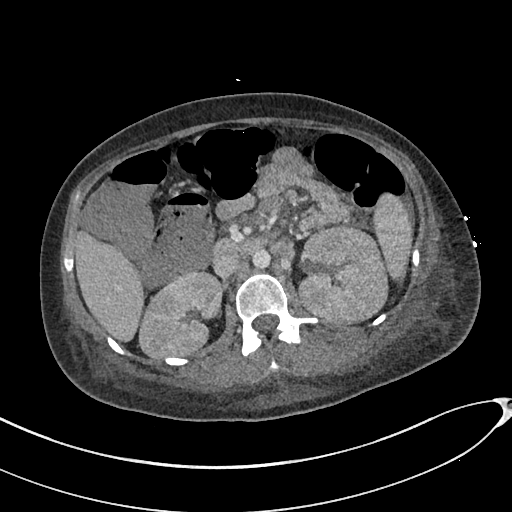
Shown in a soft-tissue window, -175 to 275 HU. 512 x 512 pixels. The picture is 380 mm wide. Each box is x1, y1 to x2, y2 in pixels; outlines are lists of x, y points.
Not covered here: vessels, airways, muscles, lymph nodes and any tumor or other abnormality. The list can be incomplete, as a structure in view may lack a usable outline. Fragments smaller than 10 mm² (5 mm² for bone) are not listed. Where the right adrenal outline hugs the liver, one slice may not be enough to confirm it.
Transverse CT slice, female aged 15, contrast given.
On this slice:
[{"structure": "vertebral canal", "location": ["x1=252 y1=313 x2=278 y2=332"]},
{"structure": "liver", "location": ["outline [78, 230, 113, 248, 136, 267, 143, 289, 143, 301, 135, 331, 126, 342, 111, 335, 95, 318, 84, 300, 76, 274, 75, 246]"]},
{"structure": "spleen", "location": ["x1=374 y1=194 x2=413 y2=279"]},
{"structure": "duodenum", "location": ["x1=213 y1=234 x2=268 y2=259"]},
{"structure": "small bowel", "location": ["outline [285, 145, 296, 147, 311, 170, 348, 204, 353, 217, 327, 224, 306, 234, 299, 233, 296, 229, 298, 220, 303, 211, 315, 201, 305, 187, 294, 185, 292, 188, 296, 194, 256, 223, 218, 220, 214, 214, 216, 203, 237, 201, 250, 194, 260, 178, 261, 165, 270, 161, 276, 148]"]},
{"structure": "large bowel", "location": ["outline [233, 125, 270, 128, 275, 131, 277, 142, 259, 162, 258, 178, 253, 188, 233, 200, 214, 196, 191, 180, 176, 161, 171, 163, 166, 178, 151, 200, 153, 218, 158, 220, 169, 195, 178, 191, 201, 192, 208, 196, 210, 202, 213, 242, 207, 267, 184, 271, 154, 293, 148, 293, 140, 270, 132, 260, 79, 226, 82, 206, 118, 161, 188, 138, 208, 128]", "outline [329, 131, 360, 138, 386, 155, 405, 177, 408, 187, 406, 196, 401, 198, 384, 192, 370, 212, 355, 207, 320, 176, 300, 152, 304, 143]"]},
{"structure": "right kidney", "location": ["outline [192, 271, 213, 275, 222, 290, 220, 308, 214, 316, 203, 318, 198, 310, 192, 310, 182, 318, 184, 323, 194, 319, 203, 322, 209, 333, 207, 340, 189, 355, 165, 359, 147, 356, 140, 347, 138, 333, 148, 304, 167, 284]"]},
{"structure": "left kidney", "location": ["outline [336, 226, 355, 228, 373, 239, 388, 282, 387, 298, 382, 307, 369, 318, 347, 325, 330, 323, 314, 316, 298, 298, 298, 287, 305, 278, 312, 275, 331, 277, 335, 273, 325, 264, 302, 261, 301, 254, 310, 236]"]},
{"structure": "bone", "location": ["x1=64 y1=258 x2=72 y2=270", "x1=108 y1=338 x2=123 y2=353", "x1=166 y1=357 x2=186 y2=365", "outline [257, 274, 266, 274, 279, 282, 287, 298, 288, 313, 292, 317, 315, 318, 317, 321, 302, 322, 298, 326, 299, 342, 288, 343, 279, 338, 281, 333, 277, 328, 279, 317, 274, 313, 260, 313, 252, 320, 251, 327, 257, 332, 256, 335, 261, 342, 256, 349, 244, 355, 242, 353, 243, 320, 236, 307, 236, 295, 241, 285]", "x1=373 y1=314 x2=385 y2=324", "x1=413 y1=250 x2=418 y2=265"]},
{"structure": "body surface (skin)", "location": ["outline [253, 92, 302, 94, 351, 108, 392, 128, 425, 155, 449, 188, 475, 245, 480, 293, 471, 328, 454, 350, 419, 371, 336, 405, 279, 419, 182, 421, 121, 409, 95, 399, 77, 387, 59, 366, 50, 348, 42, 317, 40, 253, 46, 222, 60, 188, 89, 152, 135, 122, 194, 100]"]}]